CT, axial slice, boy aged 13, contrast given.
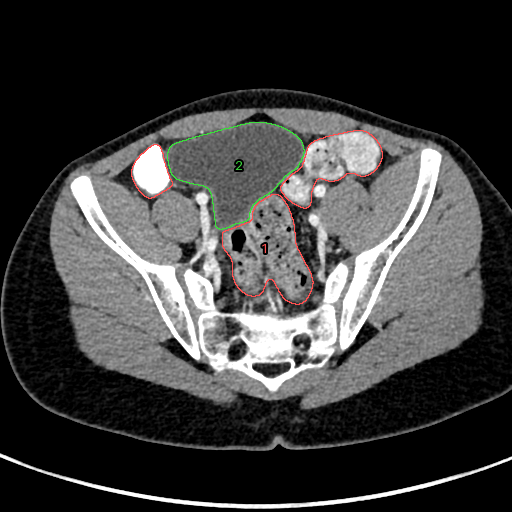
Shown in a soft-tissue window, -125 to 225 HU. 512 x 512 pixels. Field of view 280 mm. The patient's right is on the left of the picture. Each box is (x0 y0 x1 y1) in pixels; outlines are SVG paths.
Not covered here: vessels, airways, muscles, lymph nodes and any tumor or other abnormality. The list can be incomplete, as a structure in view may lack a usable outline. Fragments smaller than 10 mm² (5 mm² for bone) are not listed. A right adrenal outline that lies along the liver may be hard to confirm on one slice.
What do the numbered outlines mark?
1: large intestine
2: urinary bladder
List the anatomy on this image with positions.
- Large intestine: (131 144 172 198); outline M271 194L280 195L287 204L293 219L297 248L311 273V291L306 300L299 304L285 300L271 279L259 295L242 292L234 282L232 262L222 246V232L248 222L255 205Z; outline M353 130L366 131L379 143L382 158L377 168L365 176L347 173L334 181L317 179L311 192L310 205L306 208L288 200L281 192L280 186L302 165L308 145L319 138Z
- Urinary bladder: outline M249 122H266L289 130L301 140L303 156L294 170L252 206L246 221L219 229L215 226L209 190L202 185L176 179L170 172L167 152L176 142Z
- Skeleton: outline M80 176L89 178L108 223L136 255L149 263L174 268L175 278L184 294V302L193 324L199 350L198 359L193 357L171 332L143 276L112 249L90 225L71 188L72 182Z; outline M340 263L346 267L347 275L339 296L330 304L335 311L336 337L328 346L333 351L323 365L317 369H302L271 390L239 369L226 367L218 370L211 364V359L200 346L198 325L199 317L207 311L199 308L190 295L184 277L187 270L211 284L213 306L220 312L291 320L308 315L325 303L326 282Z with a hole M303 331L312 341L310 354L319 353L322 361L294 368L293 361L284 351L290 350L291 338Z with a hole M239 337L250 350L241 360L228 362L227 349Z with a hole M285 360L291 363L290 369L275 378H266L251 367L255 361L282 363Z; outline M427 148L435 150L441 156L430 204L417 229L393 259L378 296L355 337L342 349L340 326L343 300L354 277L355 259L362 252L385 240L402 220L418 182L421 153Z
- Outer skin contour: outline M242 88H289L313 92L446 136L467 152L491 183L510 200V394L436 425L367 443L328 449L204 451L148 443L75 423L51 413L24 390L1 350V271L44 191L67 164L89 150L173 108Z